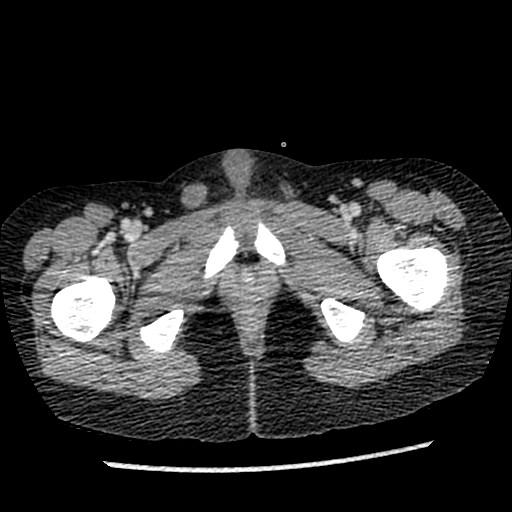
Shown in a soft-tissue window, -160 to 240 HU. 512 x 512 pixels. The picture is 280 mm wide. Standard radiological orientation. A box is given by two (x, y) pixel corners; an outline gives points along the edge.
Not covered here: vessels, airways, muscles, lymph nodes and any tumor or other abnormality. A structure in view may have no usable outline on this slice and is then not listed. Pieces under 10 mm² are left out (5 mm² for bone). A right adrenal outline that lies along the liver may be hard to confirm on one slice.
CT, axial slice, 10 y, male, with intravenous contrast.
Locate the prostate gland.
Outline (237, 266) (252, 266) (259, 271) (258, 287) (256, 290) (248, 292) (239, 290) (237, 288) (233, 279) (233, 271).
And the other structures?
- Bone: outline (83, 276) (105, 278) (115, 298) (109, 321) (95, 336) (86, 341) (78, 340) (63, 333) (51, 315) (51, 305) (55, 295) (69, 285) (84, 281); outline (178, 309) (182, 310) (183, 312) (182, 321) (179, 325) (178, 331) (170, 346) (170, 349) (166, 351) (154, 351) (152, 349) (149, 349) (150, 347) (141, 339) (140, 330) (160, 317) (173, 310); outline (228, 227) (232, 230) (234, 240) (237, 243) (235, 253) (221, 269) (210, 276) (206, 276) (206, 262) (209, 257) (209, 253); outline (260, 224) (262, 224) (281, 244) (284, 253) (284, 261) (281, 264) (277, 264) (273, 261) (270, 261) (262, 255) (256, 248) (255, 241) (257, 238) (256, 237); outline (326, 298) (332, 298) (364, 314) (364, 318) (362, 320) (363, 325) (351, 340) (345, 342) (341, 341) (332, 332) (325, 320) (320, 306); outline (421, 247) (432, 247) (438, 250) (445, 257) (449, 269) (443, 295) (431, 307) (424, 310) (405, 301) (382, 280) (377, 270) (377, 260) (383, 253) (394, 249) (419, 249)
- Body surface (skin): outline (236, 148) (279, 153) (312, 164) (376, 158) (427, 158) (447, 164) (473, 180) (509, 220) (511, 240) (510, 299) (489, 359) (476, 380) (448, 399) (398, 421) (292, 441) (249, 438) (225, 444) (179, 440) (144, 443) (85, 431) (59, 418) (28, 372) (1, 298) (1, 223) (29, 197) (48, 188) (122, 180) (158, 180) (202, 156)